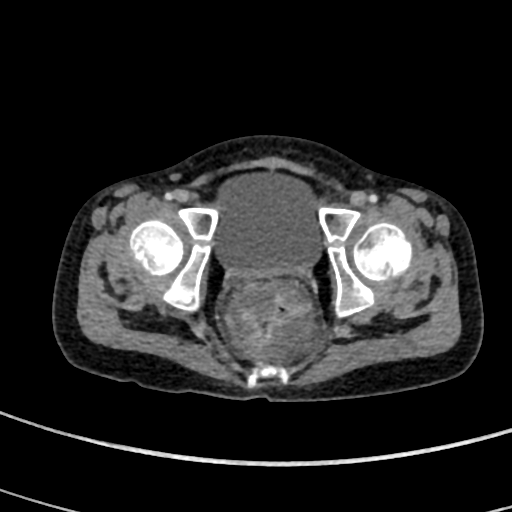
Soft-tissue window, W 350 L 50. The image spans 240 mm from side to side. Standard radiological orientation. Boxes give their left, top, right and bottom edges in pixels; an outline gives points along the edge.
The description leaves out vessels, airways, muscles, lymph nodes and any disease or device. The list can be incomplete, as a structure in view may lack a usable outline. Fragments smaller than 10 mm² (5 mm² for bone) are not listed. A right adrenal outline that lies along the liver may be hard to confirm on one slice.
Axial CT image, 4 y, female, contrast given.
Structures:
| Organ or tissue | Where |
|---|---|
| Right femoral head | outline (149, 221) (158, 221) (168, 225) (181, 242) (183, 253) (180, 262) (174, 269) (162, 276) (154, 275) (146, 270) (136, 258) (130, 244) (133, 231) (138, 226) |
| Urinary bladder | outline (257, 171) (284, 173) (310, 186) (320, 241) (309, 259) (288, 266) (232, 267) (223, 265) (216, 256) (215, 239) (220, 218) (218, 186) (232, 176) |
| Rectum | outline (277, 277) (297, 281) (307, 288) (317, 321) (313, 341) (307, 350) (286, 361) (267, 361) (254, 358) (236, 347) (226, 328) (225, 313) (231, 295) (238, 288) |
| Left femoral head | outline (383, 223) (391, 224) (405, 234) (410, 245) (411, 257) (407, 268) (398, 275) (389, 279) (373, 279) (364, 275) (358, 268) (354, 259) (354, 248) (367, 229) |
| Other bones | outline (195, 245) (198, 245) (201, 248) (208, 246) (209, 252) (199, 279) (197, 306) (194, 309) (184, 309) (164, 299) (164, 295) (171, 288) (176, 278) (186, 266) (192, 253) (192, 249); outline (189, 208) (212, 209) (217, 213) (217, 221) (211, 234) (211, 237) (208, 240) (195, 239) (190, 233) (185, 222) (180, 217) (179, 212) (181, 210); outline (321, 208) (350, 210) (357, 212) (359, 216) (343, 240) (337, 237) (329, 241) (320, 223) (319, 211); outline (331, 247) (343, 247) (345, 260) (351, 272) (371, 291) (373, 295) (373, 302) (359, 311) (354, 311) (341, 316) (338, 314) (336, 309) (338, 284) (336, 272) (328, 250) |
| Skin surface | outline (253, 135) (292, 136) (319, 142) (369, 168) (423, 186) (443, 197) (458, 211) (473, 243) (483, 306) (481, 344) (475, 358) (462, 373) (436, 385) (387, 395) (322, 403) (273, 403) (155, 391) (88, 373) (67, 359) (53, 330) (52, 297) (62, 247) (80, 208) (94, 194) (115, 182) (164, 168) (219, 142) |